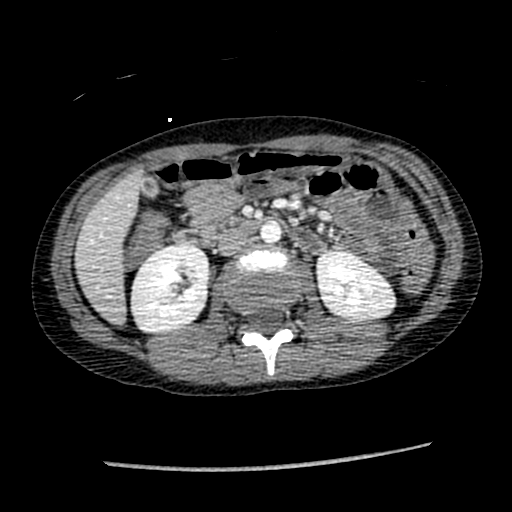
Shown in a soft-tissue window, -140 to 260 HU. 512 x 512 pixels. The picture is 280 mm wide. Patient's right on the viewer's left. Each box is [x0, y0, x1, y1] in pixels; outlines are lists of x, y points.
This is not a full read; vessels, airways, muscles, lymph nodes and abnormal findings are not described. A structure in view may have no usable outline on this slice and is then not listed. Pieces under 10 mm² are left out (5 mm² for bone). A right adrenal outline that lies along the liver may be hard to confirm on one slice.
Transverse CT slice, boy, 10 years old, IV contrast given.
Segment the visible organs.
Liver: outline 140,168 144,171 139,178 138,203 123,241 126,322 113,325 94,309 79,283 74,264 75,246 80,229 95,204 118,181; about 18.4 cm² on this slice
Gallbladder: [140, 177, 158, 197]
Duodenum: outline 267,216 278,217 291,228 299,226 308,228 320,238 324,244 324,248 316,253 304,251 291,240 276,219 264,221 251,233 226,238 210,246 178,242 171,238 171,235 176,230 202,227 231,217 258,220; about 7.1 cm² on this slice
Small intestine: outline 351,160 364,160 371,164 387,185 398,258 398,271 394,277 385,275 356,253 331,247 328,243 333,235 330,215 300,192 256,199 206,223 194,224 185,217 182,196 187,190 214,183 252,181 299,170 336,170; about 30.3 cm² on this slice
Large intestine: outline 146,209 154,209 161,212 170,219 171,224 166,232 164,244 151,251 133,269 126,271 125,257 128,242 139,217; outline 250,149 338,152 345,154 349,161 344,166 336,168 283,170 238,180 200,183 179,189 161,185 154,176 155,168 176,160 220,157; outline 404,210 415,213 421,219 435,250 434,266 428,283 423,291 415,297 403,294 399,287 401,265 395,230 400,214; about 26.3 cm² on this slice
Right kidney: outline 173,244 191,245 205,254 208,262 205,304 199,315 183,328 145,333 135,323 131,311 134,278 153,253; about 17.0 cm² on this slice
Left kidney: outline 331,251 343,251 357,256 387,280 396,299 393,310 387,316 365,322 352,322 337,317 327,310 318,289 316,264 322,254; about 12.9 cm² on this slice
Skeleton: outline 286,328 290,330 293,336 289,341 283,342 279,345 275,354 273,366 274,372 270,375 268,373 266,358 262,351 255,345 245,345 242,341 242,338 245,332 255,332 269,340 276,333
Outer skin contour: outline 269,115 321,117 385,133 415,146 439,166 463,199 481,249 479,288 459,325 421,357 367,381 321,389 237,396 188,396 129,385 93,373 62,353 38,322 32,302 31,277 40,233 65,188 102,158 161,131 212,119